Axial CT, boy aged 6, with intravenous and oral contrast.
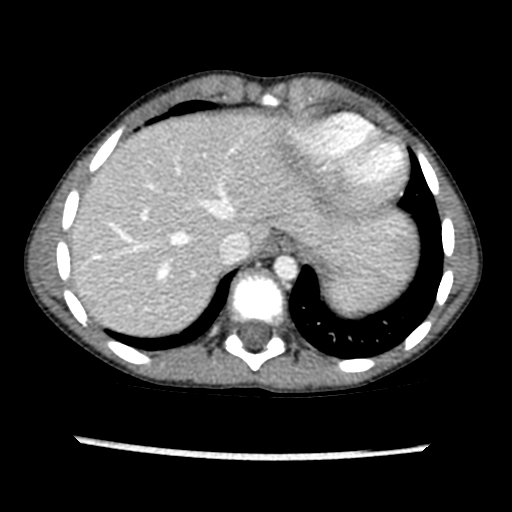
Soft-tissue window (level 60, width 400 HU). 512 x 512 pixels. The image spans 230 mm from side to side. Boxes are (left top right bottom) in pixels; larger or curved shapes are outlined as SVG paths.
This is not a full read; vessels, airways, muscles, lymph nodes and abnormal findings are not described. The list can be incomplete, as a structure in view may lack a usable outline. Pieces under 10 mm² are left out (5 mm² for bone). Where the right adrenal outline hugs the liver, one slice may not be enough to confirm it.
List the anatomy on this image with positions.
Spinal canal: (240 321 268 348)
Right lung: outline M229 274L230 279L227 296L223 306L209 327L194 339L172 347L149 350L125 343L113 335L115 333L135 338L155 339L179 334L202 314L214 296L220 281Z; (171 101 211 114); about 4.2 cm² on this slice
Left lung: outline M411 155L419 164L433 197L441 229L442 272L433 304L414 329L381 353L351 358L325 353L308 342L296 327L289 310L292 288L302 268L310 267L317 277L320 298L331 312L345 320H360L386 308L401 296L416 274L421 254L418 227L400 205L410 178Z; about 19.4 cm² on this slice
Heart: outline M323 107L362 114L387 129L405 148L408 161L405 185L398 196L380 210L359 216L325 211L307 196L287 169L283 160V144L290 128L304 113Z; about 21.2 cm² on this slice
Esophagus: (265 236 295 255)
Liver: outline M212 111L279 118L281 127L276 141L279 162L300 193L329 220L354 224L393 209L403 212L412 222L418 239L417 261L404 289L390 300H385L393 272L384 259L340 271L327 266L305 243L283 229H273L258 243L251 240L247 231L236 230L219 242V273L215 289L202 310L186 326L164 335L137 336L116 331L98 321L85 307L72 269L74 223L88 186L112 153L137 132L169 118Z; about 83.8 cm² on this slice
Spleen: (328 263 389 312); about 4.4 cm² on this slice
Skeleton: (56 241 70 279); (62 190 78 229); (64 290 86 325); outline M119 129H121V133L112 151L101 165L93 171H91L89 166L97 151L107 139Z; outline M111 341L118 342L134 349L147 357L149 361L146 363L138 364L125 360L116 354L108 346V343Z; outline M234 334L241 342L242 348L246 352L251 354H258L264 352L267 349L268 343L274 337H277L281 340L284 349L281 353L265 360L256 370H253L240 357L234 355L226 349V340L231 335Z; (233 274 281 321); (263 95 277 105); (339 359 373 372); (405 321 430 349); (418 153 438 194); (437 270 453 304); (442 218 454 255)
Outer skin contour: outline M207 70H233L264 76L299 72L343 76L386 98L425 138L453 177L469 208L482 253L481 274L475 292L457 320L431 348L377 381L334 393L167 387L142 381L105 363L67 336L43 312L26 281L24 252L31 228L61 176L81 149L135 100L167 82Z